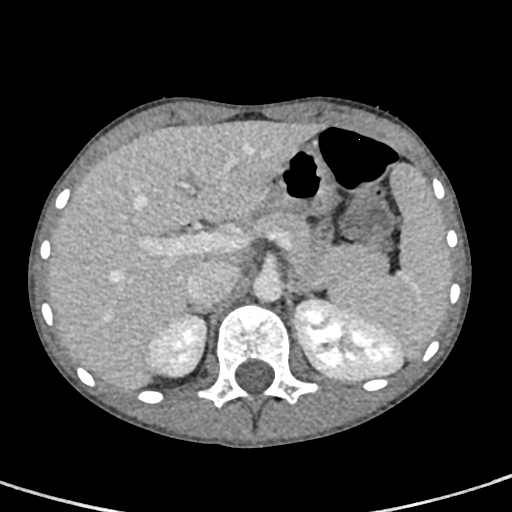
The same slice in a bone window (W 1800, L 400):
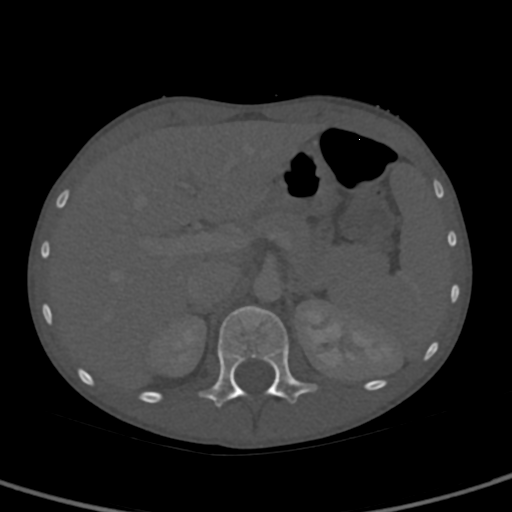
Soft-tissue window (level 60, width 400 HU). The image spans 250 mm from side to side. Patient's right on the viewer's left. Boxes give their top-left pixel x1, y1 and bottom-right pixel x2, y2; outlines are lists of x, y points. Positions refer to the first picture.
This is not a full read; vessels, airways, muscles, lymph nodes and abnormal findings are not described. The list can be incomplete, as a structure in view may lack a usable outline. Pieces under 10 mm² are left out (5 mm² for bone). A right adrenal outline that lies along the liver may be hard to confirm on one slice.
Pediatric CT, axial slice, boy, 9 years old, with contrast.
Outlined structures:
Spinal canal: outline [247, 360, 260, 360, 266, 363, 271, 368, 273, 372, 273, 378, 270, 385, 265, 389, 258, 392, 248, 392, 237, 383, 235, 377, 236, 371, 241, 364]
Liver: outline [233, 121, 326, 126, 303, 140, 286, 157, 273, 176, 263, 201, 248, 219, 216, 224, 204, 217, 165, 233, 145, 233, 139, 238, 140, 247, 151, 256, 224, 252, 227, 257, 222, 262, 199, 262, 191, 270, 186, 285, 188, 308, 164, 321, 145, 347, 144, 363, 152, 376, 147, 384, 127, 389, 94, 375, 79, 365, 64, 347, 49, 295, 50, 249, 66, 205, 96, 164, 137, 138, 163, 128]
Spleen: outline [399, 163, 413, 166, 427, 178, 441, 217, 450, 262, 445, 319, 415, 360, 405, 357, 400, 342, 390, 331, 342, 308, 328, 295, 330, 287, 342, 282, 374, 282, 396, 277, 402, 272, 400, 232, 404, 219, 391, 185, 391, 172]
Stomach: outline [304, 144, 313, 149, 333, 181, 337, 193, 335, 210, 324, 217, 310, 215, 306, 218, 286, 211, 273, 211, 252, 222, 250, 220, 264, 203, 276, 174, 290, 155]
Pancreas: outline [273, 213, 291, 214, 304, 220, 308, 228, 307, 249, 314, 257, 319, 258, 340, 246, 354, 245, 383, 254, 388, 263, 387, 273, 374, 280, 354, 278, 338, 281, 323, 289, 308, 287, 288, 259, 288, 255, 294, 249, 290, 234, 282, 230, 260, 235, 255, 229, 255, 224, 260, 219]
Small intestine: outline [326, 219, 331, 219, 333, 221, 333, 239, 330, 247, 321, 255, 316, 256, 309, 248, 309, 239, 311, 233, 310, 227, 313, 223]
Large intestine: outline [332, 125, 379, 140, 399, 153, 399, 158, 380, 183, 389, 208, 395, 214, 395, 227, 391, 235, 394, 247, 391, 251, 364, 247, 341, 231, 339, 217, 348, 207, 350, 198, 338, 185, 317, 142, 320, 133]
Left adrenal gland: x1=294 y1=286 x2=313 y2=297
Right kidney: outline [183, 315, 196, 316, 205, 323, 206, 333, 201, 356, 193, 368, 183, 375, 174, 376, 155, 373, 150, 369, 147, 362, 148, 346, 165, 323]
Left kidney: outline [311, 299, 328, 302, 391, 334, 402, 353, 401, 365, 388, 375, 362, 381, 338, 380, 320, 372, 306, 355, 295, 325, 297, 307]
Bones: x1=40 y1=241 x2=49 y2=258; x1=42 y1=303 x2=52 y2=324; x1=55 y1=189 x2=69 y2=208; x1=77 y1=368 x2=94 y2=385; x1=138 y1=391 x2=162 y2=403; outline [252, 305, 268, 310, 279, 318, 287, 335, 287, 361, 291, 375, 300, 382, 315, 384, 317, 388, 300, 394, 293, 403, 284, 397, 266, 394, 265, 391, 275, 377, 273, 367, 258, 357, 247, 357, 234, 371, 234, 379, 246, 395, 226, 400, 218, 407, 212, 400, 201, 397, 198, 393, 208, 390, 217, 381, 220, 369, 217, 349, 223, 321, 234, 310]; x1=364 y1=379 x2=387 y2=390; x1=423 y1=341 x2=438 y2=360; x1=433 y1=179 x2=444 y2=198; x1=447 y1=230 x2=456 y2=246; x1=450 y1=284 x2=459 y2=303
Skin surface: outline [307, 96, 346, 98, 389, 112, 419, 136, 447, 176, 467, 235, 471, 286, 461, 329, 445, 360, 413, 393, 359, 425, 317, 439, 269, 447, 231, 448, 167, 437, 128, 423, 91, 402, 65, 379, 48, 356, 34, 325, 28, 296, 32, 239, 46, 198, 58, 178, 103, 127, 125, 112, 153, 100, 193, 97, 234, 104, 262, 104]